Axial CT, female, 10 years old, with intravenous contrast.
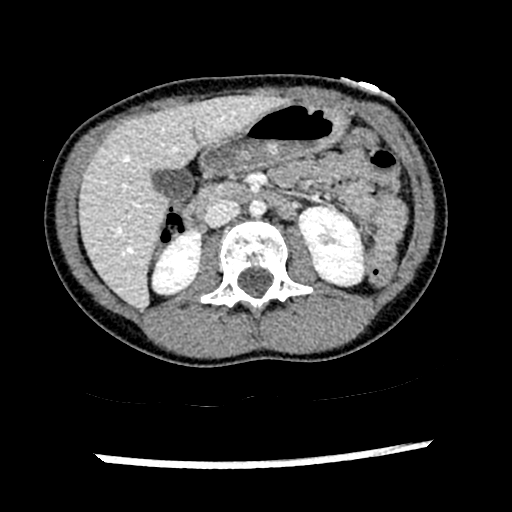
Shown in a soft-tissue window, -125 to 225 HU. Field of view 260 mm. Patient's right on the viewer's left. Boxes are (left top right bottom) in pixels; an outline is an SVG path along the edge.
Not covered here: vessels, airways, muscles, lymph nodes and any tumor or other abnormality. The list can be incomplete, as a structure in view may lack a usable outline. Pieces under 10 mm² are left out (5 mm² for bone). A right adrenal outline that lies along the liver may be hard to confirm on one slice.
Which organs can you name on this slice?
Liver, gallbladder, right kidney, large intestine, duodenum, stomach, pancreas, spinal canal, small intestine and left kidney.
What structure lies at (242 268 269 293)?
Spinal canal.
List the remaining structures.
Liver: outline M232 95L283 97L289 101L267 109L227 137L201 147L182 167L162 166L151 173V188L167 203L146 271L149 304L138 310L103 280L84 246L79 223V194L86 168L98 147L121 124L153 112Z
Gallbladder: (152 168 194 198)
Right kidney: (152 229 200 295)
Large intestine: outline M196 188L198 190L197 193L183 207L181 212L185 229L176 235L160 250H158V237L166 217L169 202L171 200H185L192 194Z; outline M355 127H362L375 131L379 136L380 141L395 156L398 166L391 183L375 182L370 179L367 161L360 149L343 151L340 148L342 141Z; (365 262 396 287)
Duodenum: outline M197 196H204L217 199L204 212L203 218L207 226V229L204 232H201L195 227L188 228L184 220V210Z; outline M244 190L251 194L266 191L284 198L295 210V219H285L279 217L276 214V209L270 206L261 198H253L247 204H243L231 199H223V197L225 196L237 195Z
Stomach: outline M294 102L331 104L341 108L349 121L346 133L338 142L324 149L248 171L220 175L209 173L201 167L199 156L205 148L239 133L263 114Z
Pancreas: (200 182 241 196)
Small intestine: outline M356 151L362 155L366 176L374 184L391 185L400 169L397 194L407 204L408 216L393 259H365L376 241L374 228L359 221L340 196L310 187L320 183V179H303L286 188L275 185L267 177L270 168L295 159L327 152L348 154Z
Left kidney: outline M318 206L341 212L357 230L363 258V276L354 285L341 286L331 283L322 278L314 268L298 219L304 210Z
Skeleton: outline M256 221L267 223L279 232L287 250L285 270L288 277L297 284L310 287L311 292L289 295L283 301L276 297L270 298L259 306H254L246 300H238L230 307L224 303H203L201 297L213 292L222 283L220 252L226 235L237 225Z with a hole M252 263L267 268L274 276L272 285L259 299L247 294L237 284L238 275Z
Outer skin contour: outline M273 73L362 81L383 90L401 106L425 140L445 190L447 227L437 268L418 301L396 325L364 347L333 359H266L195 367L171 363L139 351L95 323L71 297L54 267L46 242L44 209L50 174L58 153L69 136L87 119L148 88L187 78Z